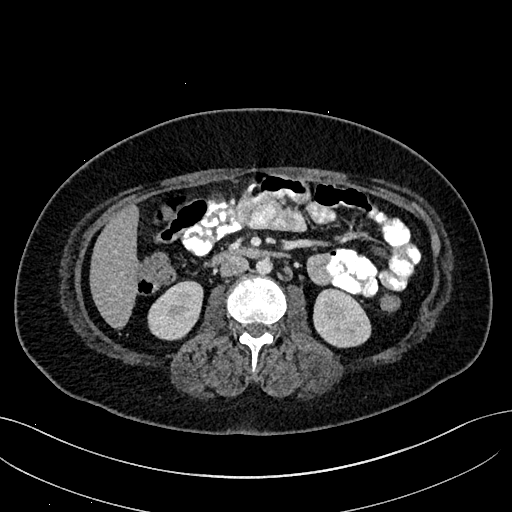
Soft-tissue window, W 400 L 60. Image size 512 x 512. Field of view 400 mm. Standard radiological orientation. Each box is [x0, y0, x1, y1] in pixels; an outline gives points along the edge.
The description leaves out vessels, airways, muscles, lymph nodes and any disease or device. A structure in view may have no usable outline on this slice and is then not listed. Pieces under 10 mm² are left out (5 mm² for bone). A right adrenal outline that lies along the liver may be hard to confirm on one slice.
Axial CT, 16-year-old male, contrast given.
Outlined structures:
Liver at outline 130,204 138,209 134,261 135,296 126,323 120,328 114,328 103,318 92,297 91,257 96,241 105,226. Large intestine: [135, 251, 176, 296]; [380, 294, 401, 311]. Right kidney: [148, 281, 202, 340]. Small intestine: outline 269,173 298,178 312,186 320,182 339,187 353,186 365,192 374,205 389,217 399,217 411,233 409,241 421,253 421,260 414,266 407,286 402,291 395,291 383,286 378,279 377,292 366,298 330,283 316,285 310,279 306,270 309,256 337,248 355,250 370,259 380,271 388,266 392,247 385,241 380,226 353,207 338,206 335,220 319,225 311,220 302,204 299,209 307,226 304,231 238,229 222,237 207,253 199,256 189,252 178,238 170,243 154,241 155,234 162,228 152,222 153,213 167,197 181,193 187,194 189,200 199,196 238,200 250,184 259,183. Duodenum at outline 243,247 285,253 290,256 288,258 277,256 261,256 256,258 250,258 242,254 232,254 215,265 212,265 210,262 211,258 219,252 227,250 234,251. Spinal canal at [248, 323, 264, 336]. Left kidney at outline 328,288 340,290 353,298 365,313 371,326 371,332 363,343 352,347 337,347 328,343 317,331 313,322 314,304 318,294. The skeleton is at [227, 277, 286, 324]; outline 244,332 246,332 254,338 258,338 266,332 273,337 270,343 264,343 258,350 256,365 253,370 252,351 248,345 241,343 239,340 240,336. Outer skin contour at outline 227,108 284,108 348,120 404,144 447,179 465,203 479,231 491,278 489,330 479,354 468,367 422,397 356,423 293,435 200,435 137,423 79,401 59,389 32,362 16,331 14,292 26,243 54,193 83,164 129,136 174,118.